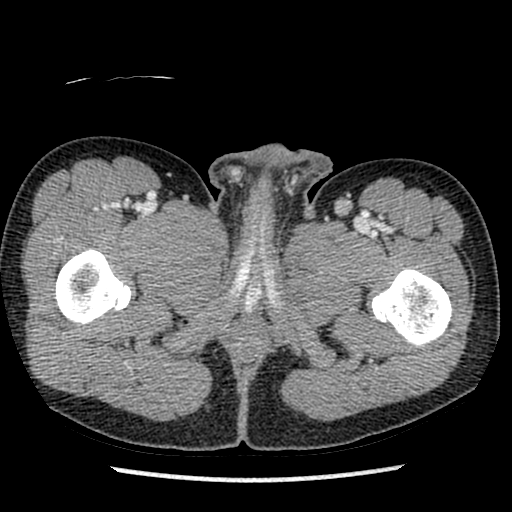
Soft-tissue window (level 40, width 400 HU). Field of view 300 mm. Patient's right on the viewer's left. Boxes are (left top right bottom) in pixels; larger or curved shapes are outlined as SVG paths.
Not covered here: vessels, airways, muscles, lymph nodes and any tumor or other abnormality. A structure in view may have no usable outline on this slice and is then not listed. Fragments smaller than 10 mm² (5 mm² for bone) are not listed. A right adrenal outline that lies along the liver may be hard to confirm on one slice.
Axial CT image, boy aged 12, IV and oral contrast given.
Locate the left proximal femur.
Outline M405 270L419 272L436 283L445 291L449 300L450 318L447 326L439 336L424 343L409 340L391 321L379 319L373 310L374 298L386 292Z.
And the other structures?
Right proximal femur: outline M91 250L103 256L111 274L129 290V298L122 308H110L89 321H74L64 314L58 303L56 282L65 264L76 256Z
Gonad (testis): (309 152 329 173)
Skin surface: outline M90 136H117L146 142L176 155L199 171L206 170L226 154L267 143L318 152L338 168L371 160L408 158L445 170L476 203L489 233L497 267L499 330L476 384L457 401L413 423L347 445L309 451L268 452L243 447L211 452L153 449L104 437L70 421L45 400L16 344L1 298L0 241L1 228L12 202L33 166L59 145Z